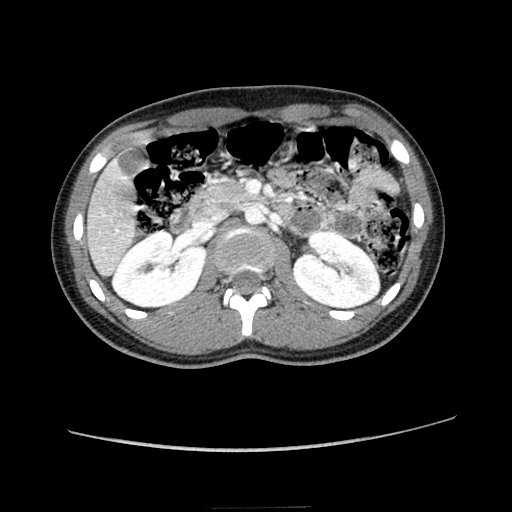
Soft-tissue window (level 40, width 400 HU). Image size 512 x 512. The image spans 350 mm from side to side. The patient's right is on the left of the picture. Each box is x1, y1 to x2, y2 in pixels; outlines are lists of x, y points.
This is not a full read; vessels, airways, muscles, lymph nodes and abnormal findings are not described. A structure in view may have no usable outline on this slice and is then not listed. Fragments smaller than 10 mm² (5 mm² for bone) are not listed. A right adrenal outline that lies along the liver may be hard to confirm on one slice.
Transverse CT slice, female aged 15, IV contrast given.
Anatomy:
Vertebral canal: outline [243, 270, 253, 271, 259, 277, 258, 286, 251, 292, 240, 292, 232, 286, 232, 280, 234, 276]
Liver: outline [113, 158, 117, 171, 131, 182, 134, 226, 128, 247, 113, 271, 108, 276, 103, 276, 95, 268, 88, 252, 86, 224, 95, 185]
Gallbladder: outline [131, 148, 142, 149, 147, 155, 148, 163, 144, 168, 133, 175, 124, 175, 118, 170, 116, 164, 117, 157, 123, 151]
Pancreas: outline [230, 181, 239, 183, 247, 192, 257, 193, 259, 197, 254, 200, 243, 202, 211, 201, 201, 197, 198, 194, 203, 189, 209, 186]
Duodenum: outline [196, 197, 199, 200, 188, 224, 181, 231, 177, 233, 172, 232, 170, 230, 170, 227, 175, 217, 189, 202]
Small bowel: outline [312, 167, 329, 168, 347, 183, 354, 182, 372, 170, 388, 170, 400, 190, 395, 195, 387, 189, 379, 188, 371, 201, 360, 205, 363, 228, 355, 238, 328, 230, 300, 236, 288, 227, 273, 209, 273, 205, 278, 202, 310, 205, 326, 203, 309, 191, 276, 186, 269, 180, 267, 173, 275, 168, 296, 170]
Large bowel: outline [255, 119, 279, 121, 289, 133, 313, 131, 326, 125, 355, 126, 379, 137, 387, 145, 389, 159, 383, 167, 372, 168, 347, 181, 327, 159, 318, 163, 297, 163, 293, 157, 293, 141, 284, 144, 261, 169, 238, 165, 222, 145, 208, 160, 204, 184, 177, 211, 169, 226, 144, 235, 136, 234, 132, 180, 149, 165, 145, 148, 147, 142, 165, 134, 206, 126, 214, 126, 222, 132]; outline [380, 191, 391, 194, 409, 220, 403, 259, 397, 271, 391, 275, 386, 275, 379, 270, 364, 244, 364, 217, 361, 206, 372, 202]
Right kidney: outline [157, 232, 165, 232, 171, 237, 171, 246, 161, 261, 163, 268, 167, 268, 172, 274, 180, 255, 188, 247, 204, 248, 203, 266, 196, 284, 184, 297, 159, 306, 138, 305, 123, 299, 115, 292, 112, 278, 123, 256, 137, 243]
Left kidney: outline [317, 232, 337, 234, 368, 256, 379, 277, 379, 290, 372, 299, 355, 307, 340, 308, 320, 303, 301, 289, 294, 277, 293, 267, 303, 255, 319, 257, 309, 242, 310, 236]
Bone: x1=73 y1=214 x2=82 y2=239; x1=90 y1=154 x2=106 y2=172; x1=90 y1=280 x2=104 y2=300; x1=125 y1=309 x2=146 y2=318; outline [264, 287, 268, 290, 270, 296, 269, 298, 266, 298, 266, 304, 264, 306, 259, 306, 254, 312, 252, 318, 251, 333, 249, 335, 244, 335, 242, 333, 241, 316, 236, 309, 230, 307, 228, 301, 227, 303, 224, 303, 225, 293, 228, 289, 230, 289, 232, 290, 232, 295, 237, 294, 246, 301, 248, 301, 255, 294, 261, 293, 262, 288]; x1=227 y1=228 x2=248 y2=237; x1=243 y1=265 x2=260 y2=271; x1=329 y1=310 x2=353 y2=320; x1=381 y1=283 x2=399 y2=305; outline [394, 141, 398, 141, 405, 148, 409, 158, 407, 163, 400, 161, 392, 153, 391, 147]; x1=413 y1=204 x2=424 y2=227
Body surface (skin): outline [267, 84, 317, 86, 359, 94, 389, 112, 416, 141, 437, 181, 445, 219, 441, 259, 422, 304, 409, 322, 378, 348, 350, 359, 319, 365, 239, 359, 210, 367, 185, 369, 146, 361, 107, 344, 89, 329, 71, 306, 52, 260, 50, 234, 54, 208, 74, 161, 104, 127, 137, 108, 196, 90]